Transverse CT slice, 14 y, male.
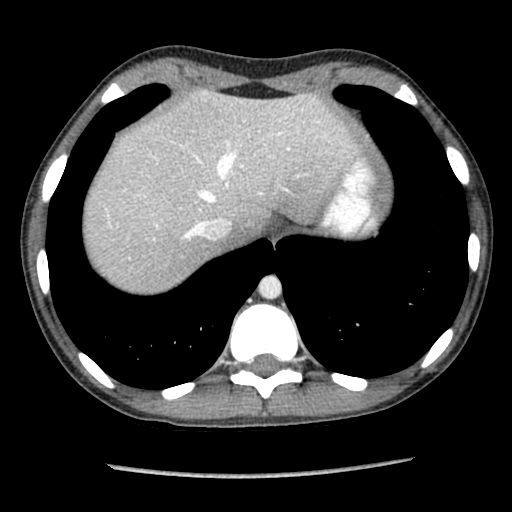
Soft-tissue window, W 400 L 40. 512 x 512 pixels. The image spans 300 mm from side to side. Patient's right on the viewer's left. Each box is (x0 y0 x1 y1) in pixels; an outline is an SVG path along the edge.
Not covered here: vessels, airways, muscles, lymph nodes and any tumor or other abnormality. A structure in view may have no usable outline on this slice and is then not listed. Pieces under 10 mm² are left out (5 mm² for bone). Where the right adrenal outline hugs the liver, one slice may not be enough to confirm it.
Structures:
| Label | Position |
|---|---|
| Right lung | outline M151 84H161L167 89V94L113 132L85 190L79 233L89 268L118 292L138 298H153L177 289L209 262L258 240L265 239L273 250V270L259 279L233 315L225 343L214 361L188 381L157 389L137 387L118 380L74 342L54 305L46 252L50 201L78 139L106 105Z |
| Liver | outline M197 89L256 100L304 92L315 94L325 100L351 130L357 144L356 154L342 167L311 221H298L275 210L258 237L211 256L169 289L154 294L123 291L102 278L86 254L82 220L90 189L104 160L124 134L167 112Z |
| Spinal canal | (248 352 281 377) |
| Esophagus | (270 221 283 233) |
| Left lung | outline M341 86L375 88L418 112L441 146L461 186L467 216V282L455 316L414 361L391 373L371 377L335 371L315 357L302 338L284 297L282 281L276 273L278 259L275 252L277 244L284 238L302 236L344 245L365 244L378 238L394 213L397 194L394 170L368 128L362 109L336 96V89Z |
| Stomach | outline M359 156L366 158L375 170L374 201L377 206V216L375 226L371 231L360 237L352 238L322 229L316 225V220L343 169Z |
| Bones | (37 251 48 292); outline M63 155L65 156V165L63 171L53 192L45 200L43 198L42 190L46 174L50 166Z; outline M80 354H84L97 365L111 382L112 387H108L101 383L84 367L79 358Z; (102 83 123 102); (163 383 193 399); outline M259 304L273 306L284 312L292 320L298 336L297 348L292 358L282 360L272 353H258L248 362L239 361L232 354L230 342L235 321L244 311Z; outline M281 370L298 372L301 375V379L298 382H286L278 384L272 389L267 397L262 396L253 385L234 383L231 379V376L241 371L251 372L262 379H266Z; (332 373 366 390); (395 85 416 103); outline M447 330H450L452 333L449 343L432 362L424 367L422 366L426 356L433 345Z; outline M448 148H452L457 151L465 162L468 174V179L465 183L457 177L450 164L447 154Z; (468 234 479 269) |
| Skin surface | outline M169 45L194 46L258 58L330 48L369 52L405 72L460 134L479 167L489 195L493 221L491 265L483 301L465 344L449 366L421 390L383 411L338 421L234 429L181 427L135 419L115 411L85 390L62 366L38 324L24 278L20 230L26 196L48 149L102 79L129 58Z |